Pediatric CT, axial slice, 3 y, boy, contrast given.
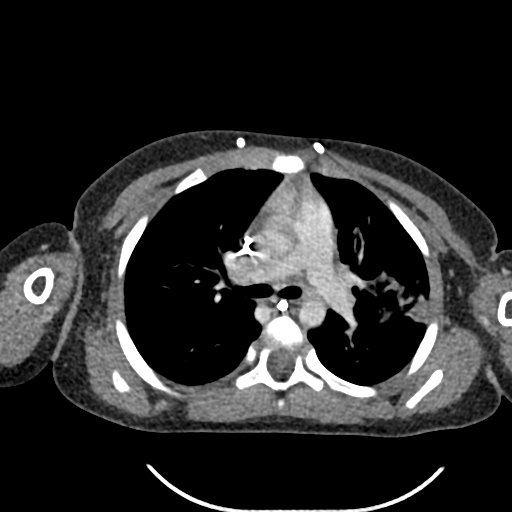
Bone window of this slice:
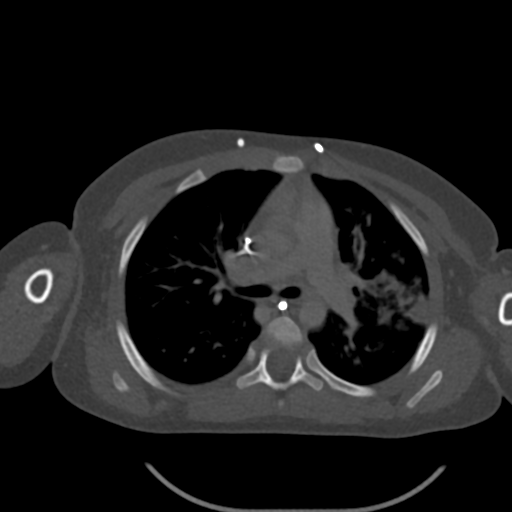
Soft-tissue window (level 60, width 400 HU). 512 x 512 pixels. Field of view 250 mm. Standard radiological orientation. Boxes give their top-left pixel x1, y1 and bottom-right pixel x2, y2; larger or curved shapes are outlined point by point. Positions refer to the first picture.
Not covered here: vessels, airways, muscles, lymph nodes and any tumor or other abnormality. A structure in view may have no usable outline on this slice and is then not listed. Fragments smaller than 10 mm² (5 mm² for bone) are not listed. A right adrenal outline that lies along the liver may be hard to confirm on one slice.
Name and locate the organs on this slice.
| Organ or tissue | Where |
|---|---|
| Right lung | outline [225, 170, 269, 170, 275, 174, 275, 185, 237, 238, 236, 248, 216, 246, 222, 266, 201, 266, 217, 277, 209, 290, 214, 292, 213, 302, 217, 304, 220, 301, 223, 290, 233, 294, 237, 287, 262, 284, 270, 288, 270, 293, 263, 297, 242, 296, 254, 304, 253, 319, 260, 329, 239, 362, 227, 373, 210, 381, 182, 383, 157, 371, 138, 350, 126, 316, 126, 271, 136, 245, 158, 213, 175, 196]; area 49.8 cm² |
| Esophagus | x1=264 y1=297 x2=296 y2=317; area 1.2 cm² |
| Vertebral canal | x1=268 y1=351 x2=293 y2=377 |
| Thymus | x1=277 y1=176 x2=289 y2=189 |
| Left lung | outline [356, 290, 364, 290, 376, 297, 392, 294, 393, 301, 403, 314, 425, 328, 411, 358, 394, 374, 369, 385, 353, 383, 333, 373, 319, 359, 308, 338, 308, 333, 321, 326, 331, 310, 346, 323, 345, 333, 350, 339, 358, 326, 354, 315]; outline [314, 174, 351, 180, 372, 193, 388, 209, 421, 254, 429, 286, 426, 296, 414, 293, 384, 271, 374, 279, 364, 279, 340, 258, 338, 228, 328, 203, 312, 180]; x1=377 y1=282 x2=385 y2=288; area 32.8 cm² |
| Bone | x1=24 y1=268 x2=53 y2=303; x1=113 y1=373 x2=127 y2=391; outline [119, 322, 123, 325, 136, 350, 160, 382, 162, 387, 155, 387, 146, 381, 132, 367, 126, 358, 120, 344, 116, 329, 116, 326]; outline [142, 219, 145, 220, 145, 226, 135, 243, 123, 270, 120, 271, 120, 255, 124, 241, 134, 226]; x1=177 y1=170 x2=204 y2=191; outline [264, 350, 268, 352, 265, 364, 266, 369, 276, 382, 286, 382, 294, 370, 296, 361, 299, 358, 304, 360, 308, 353, 313, 351, 319, 362, 329, 372, 346, 382, 369, 388, 373, 393, 369, 396, 358, 397, 334, 389, 325, 382, 320, 389, 316, 390, 303, 381, 298, 381, 282, 389, 275, 389, 260, 382, 242, 388, 239, 387, 237, 380, 257, 365, 260, 354]; x1=248 y1=349 x2=255 y2=359; x1=266 y1=316 x2=301 y2=345; x1=273 y1=156 x2=302 y2=172; outline [393, 204, 405, 214, 419, 231, 427, 247, 426, 252, 424, 252, 418, 246, 400, 222, 391, 208]; outline [438, 370, 441, 372, 441, 379, 438, 384, 427, 392, 413, 406, 408, 406, 407, 402, 423, 386, 432, 374]; outline [433, 324, 437, 328, 433, 345, 422, 364, 417, 369, 412, 371, 411, 365, 416, 352, 428, 328]; x1=498 y1=292 x2=511 y2=325 |
| Body surface (skin) | outline [196, 130, 247, 130, 378, 146, 422, 164, 462, 192, 481, 209, 499, 239, 511, 250, 510, 403, 470, 425, 403, 437, 275, 432, 158, 433, 120, 425, 75, 405, 56, 385, 51, 365, 46, 365, 32, 379, 1, 387, 1, 245, 41, 224, 66, 220, 84, 191, 101, 174, 135, 150, 167, 136] |